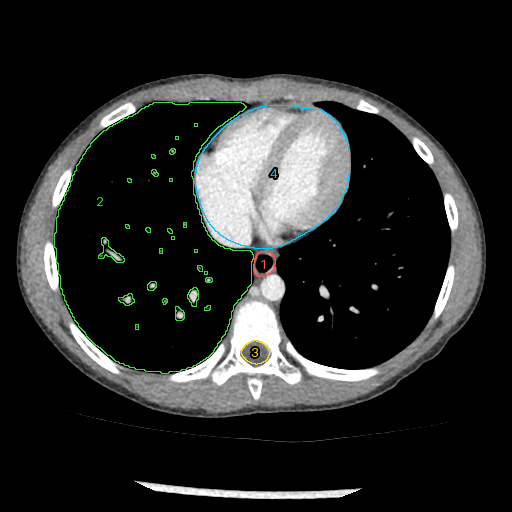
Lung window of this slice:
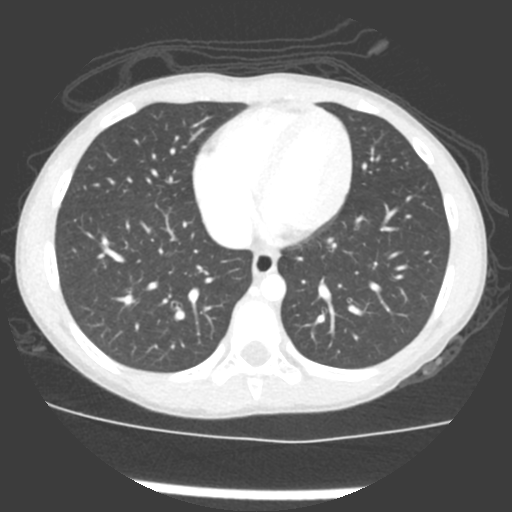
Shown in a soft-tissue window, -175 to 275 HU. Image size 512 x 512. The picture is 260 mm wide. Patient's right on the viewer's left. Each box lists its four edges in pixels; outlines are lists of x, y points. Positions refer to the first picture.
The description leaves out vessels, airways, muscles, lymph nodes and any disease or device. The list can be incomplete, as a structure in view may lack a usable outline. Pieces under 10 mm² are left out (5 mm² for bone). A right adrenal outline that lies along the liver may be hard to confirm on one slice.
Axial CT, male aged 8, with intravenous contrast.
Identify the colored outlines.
1: esophagus
2: right lung
3: vertebral canal
4: heart
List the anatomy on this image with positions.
The vertebral canal is at left=241, top=340, right=269, bottom=364. Right lung at outline (153, 102) (241, 102) (246, 106) (219, 126) (201, 146) (191, 175) (195, 201) (207, 233) (225, 248) (252, 252) (251, 284) (233, 306) (227, 330) (213, 352) (192, 367) (168, 373) (135, 369) (119, 363) (86, 336) (64, 300) (54, 247) (58, 209) (76, 165) (90, 143) (109, 126) with a hole (103, 237) (108, 246) (123, 257) (122, 262) (106, 254) (98, 257) (103, 252) with a hole (194, 287) (198, 291) (195, 306) (187, 297) with a hole (129, 293) (134, 300) (130, 304) (118, 299) with a hole (176, 306) (184, 313) (181, 320) (175, 318); area 95.2 cm². The left lung is at outline (322, 102) (336, 102) (358, 112) (374, 114) (398, 130) (433, 173) (441, 191) (449, 227) (449, 256) (443, 280) (423, 328) (384, 361) (356, 369) (333, 367) (305, 357) (294, 346) (280, 318) (280, 307) (286, 293) (286, 282) (277, 265) (281, 250) (297, 244) (325, 224) (340, 209) (350, 189) (350, 138) (341, 121) (319, 105) with a hole (322, 280) (330, 291) (330, 303) (334, 309) (332, 332) (329, 330) (329, 308) (317, 292); area 73.3 cm². Heart: outline (266, 105) (294, 105) (329, 114) (346, 138) (349, 174) (341, 200) (325, 220) (283, 245) (254, 248) (226, 239) (209, 224) (196, 192) (195, 172) (202, 151) (227, 123) (249, 110); area 45.2 cm². Thymus: left=292, top=101, right=311, bottom=107. The esophagus is at left=253, top=251, right=275, bottom=276; area 1.3 cm². Bone: left=43, top=243, right=57, bottom=289; left=52, top=170, right=70, bottom=206; outline (70, 324) (73, 324) (95, 347) (115, 365) (118, 371) (117, 373) (114, 373) (102, 367) (83, 350) (74, 337) (70, 328); left=101, top=103, right=134, bottom=126; outline (222, 344) (224, 348) (223, 352) (206, 377) (183, 382) (178, 382) (171, 379) (171, 377) (174, 374) (188, 370) (204, 362); outline (253, 301) (266, 304) (273, 312) (280, 338) (277, 346) (291, 366) (283, 364) (278, 369) (283, 374) (299, 372) (300, 378) (297, 382) (290, 384) (275, 374) (247, 372) (233, 374) (221, 384) (212, 379) (212, 374) (222, 369) (219, 366) (232, 348) (231, 339) (240, 308) with a hole (252, 339) (263, 342) (271, 352) (270, 358) (256, 368) (247, 363) (239, 354) (243, 346); left=248, top=379, right=261, bottom=399; outline (288, 343) (300, 356) (316, 364) (342, 370) (373, 369) (376, 371) (376, 373) (365, 379) (356, 381) (334, 380) (314, 375) (310, 373) (305, 366) (287, 349) (286, 346); left=357, top=100, right=377, bottom=112; left=413, top=138, right=433, bottom=163; outline (450, 266) (452, 266) (454, 270) (454, 279) (452, 287) (444, 308) (437, 316) (435, 316) (436, 302) (440, 294) (447, 270); left=444, top=194, right=458, bottom=229. Body surface (skin): outline (188, 74) (236, 78) (293, 74) (346, 84) (391, 103) (442, 146) (464, 177) (479, 210) (485, 241) (485, 272) (479, 298) (470, 316) (433, 357) (385, 392) (346, 407) (204, 418) (165, 413) (132, 401) (87, 376) (56, 348) (31, 314) (17, 275) (19, 225) (32, 188) (60, 144) (98, 108) (138, 86).